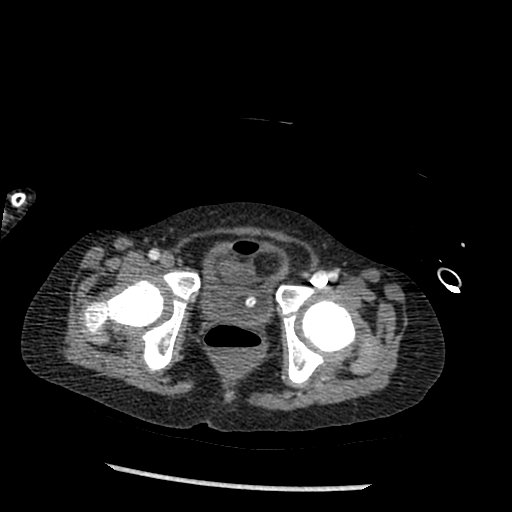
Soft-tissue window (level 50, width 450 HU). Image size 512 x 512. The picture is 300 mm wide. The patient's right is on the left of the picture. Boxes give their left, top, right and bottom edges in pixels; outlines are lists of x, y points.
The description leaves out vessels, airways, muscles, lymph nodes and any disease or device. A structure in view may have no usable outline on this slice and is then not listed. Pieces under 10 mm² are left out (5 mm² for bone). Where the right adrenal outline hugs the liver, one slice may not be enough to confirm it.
Pediatric CT, axial slice, girl, 6 years old, with intravenous and oral contrast.
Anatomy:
[{"structure": "large intestine", "location": ["outline (236, 239) (258, 239) (283, 250) (287, 254) (287, 274) (268, 291) (242, 289) (221, 303) (204, 299) (203, 267) (207, 253) (217, 244)"]},
{"structure": "urinary bladder", "location": ["outline (254, 293) (268, 294) (272, 300) (272, 317) (268, 322) (262, 325) (250, 326) (229, 321) (207, 320) (201, 316) (201, 306) (203, 304) (224, 307) (239, 296)"]},
{"structure": "rectum", "location": ["outline (216, 323) (232, 324) (257, 330) (268, 341) (267, 349) (262, 358) (247, 374) (234, 383) (228, 383) (219, 374) (202, 342) (205, 331)"]},
{"structure": "right proximal femur", "location": ["outline (144, 279) (160, 292) (163, 299) (162, 310) (153, 322) (144, 326) (133, 326) (108, 317) (93, 332) (90, 331) (85, 316) (86, 307) (90, 302) (108, 300)"]},
{"structure": "left femoral head", "location": ["outline (324, 301) (335, 302) (342, 306) (349, 314) (354, 328) (354, 338) (346, 345) (335, 350) (325, 350) (316, 347) (308, 340) (303, 330) (303, 319) (307, 311) (315, 303)"]},
{"structure": "other bones", "location": ["outline (174, 300) (184, 303) (185, 307) (183, 317) (173, 343) (171, 358) (169, 362) (162, 368) (152, 369) (144, 359) (145, 341) (142, 337) (146, 332) (161, 325) (172, 316)", "outline (171, 272) (194, 273) (198, 276) (200, 285) (196, 291) (192, 292) (189, 295) (187, 299) (184, 299) (176, 295) (164, 279) (164, 276)", "outline (282, 285) (302, 286) (310, 288) (313, 290) (313, 293) (295, 311) (291, 311) (285, 314) (282, 312) (282, 308) (276, 299) (276, 292)", "outline (293, 315) (295, 316) (293, 327) (296, 336) (309, 350) (320, 355) (323, 360) (311, 374) (300, 383) (293, 382) (288, 375) (289, 358) (284, 318) (288, 318)"]},
{"structure": "skin surface", "location": ["outline (226, 202) (269, 204) (306, 216) (349, 248) (409, 278) (429, 301) (445, 346) (443, 366) (429, 390) (406, 409) (348, 425) (308, 431) (220, 431) (202, 425) (170, 429) (135, 419) (50, 383) (26, 364) (20, 345) (26, 312) (54, 265) (71, 246) (98, 230) (129, 231) (183, 210)"]}]